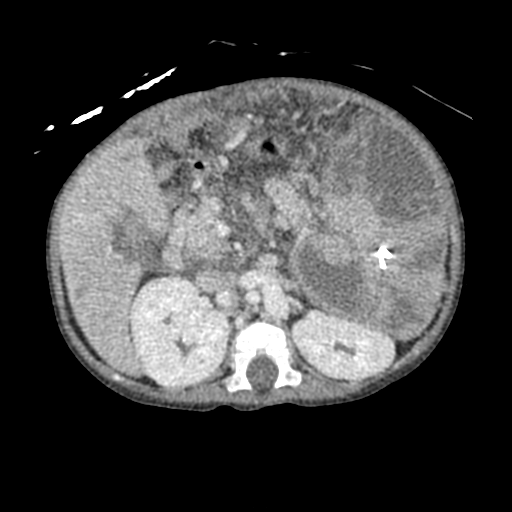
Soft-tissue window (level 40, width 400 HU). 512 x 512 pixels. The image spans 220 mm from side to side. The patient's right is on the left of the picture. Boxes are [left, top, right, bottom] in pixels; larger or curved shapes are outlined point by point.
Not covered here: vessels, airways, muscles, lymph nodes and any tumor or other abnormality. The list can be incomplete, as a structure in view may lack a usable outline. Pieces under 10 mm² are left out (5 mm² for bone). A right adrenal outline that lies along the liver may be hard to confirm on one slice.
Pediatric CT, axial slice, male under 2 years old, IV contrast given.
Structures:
| Label | Position |
|---|---|
| Liver | outline 134,135 141,139 143,152 169,217 163,238 151,242 126,242 115,249 141,268 128,310 131,345 143,373 139,378 111,367 82,331 66,285 59,251 60,221 74,187 102,150; [220, 87, 275, 111] |
| Right kidney | outline 163,276 187,280 197,290 197,304 204,310 218,310 228,324 222,360 203,379 183,388 165,387 145,372 136,353 131,329 130,313 139,291 149,281 |
| Small intestine | outline 159,119 170,128 188,131 191,144 208,147 214,152 224,180 223,196 217,193 201,194 193,210 183,201 170,214 146,156 142,137 137,133 143,126; [203, 110, 250, 159]; outline 239,191 253,192 262,195 271,201 271,213 268,224 273,230 273,239 267,239 264,237 253,224 238,199 237,192 |
| Duodenum | outline 182,204 185,204 189,211 188,215 183,220 183,224 186,228 186,233 180,247 180,254 184,267 181,271 175,271 164,262 163,248 166,236 170,229 172,216 174,212 |
| Large intestine | [167, 106, 214, 129] |
| Pancreas | [181, 195, 229, 264]; outline 269,177 280,178 287,182 303,200 313,215 313,219 297,234 294,234 290,229 278,229 272,224 272,215 275,204 264,189 264,181 |
| Stomach | [242, 133, 290, 161] |
| Spinal canal | [246, 356, 278, 390] |
| Spleen | outline 365,111 384,116 410,140 431,172 445,211 447,247 443,296 426,328 409,340 398,340 385,331 323,308 302,289 292,270 297,237 315,216 292,183 289,173 297,170 304,161 314,158 344,123 |
| Left kidney | outline 311,309 387,335 395,349 389,367 359,380 333,378 316,369 300,353 291,333 292,324 302,319 |
| Bones | [113, 374, 121, 379]; outline 257,322 264,322 283,331 286,342 285,346 289,352 288,364 292,370 300,374 301,378 296,385 285,384 275,387 279,369 275,360 262,348 257,349 255,355 247,363 245,376 250,388 232,391 228,389 236,372 233,355 239,351 235,345 236,338 242,330 |
| Skin surface | outline 270,76 310,77 355,88 406,117 437,150 457,192 465,236 463,280 451,321 433,350 412,371 370,395 344,403 276,405 250,410 183,410 129,399 92,375 73,354 59,329 50,297 45,257 47,225 54,200 81,159 142,108 177,94 |